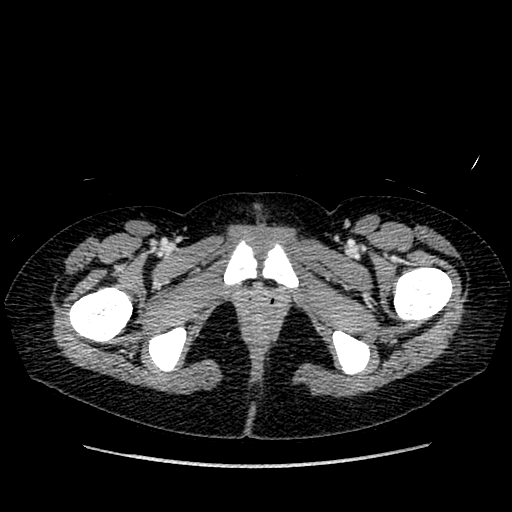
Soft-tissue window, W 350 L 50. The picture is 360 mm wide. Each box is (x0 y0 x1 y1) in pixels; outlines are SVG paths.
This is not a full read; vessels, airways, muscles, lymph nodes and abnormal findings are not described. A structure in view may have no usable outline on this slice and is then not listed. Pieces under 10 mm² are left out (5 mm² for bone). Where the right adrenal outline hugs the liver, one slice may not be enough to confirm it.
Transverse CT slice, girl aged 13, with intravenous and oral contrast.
Anatomy:
[{"structure": "right proximal femur", "location": ["(70 287 132 340)"]},
{"structure": "rectum", "location": ["(252 314 266 341)"]},
{"structure": "left proximal femur", "location": ["(394 268 451 319)"]},
{"structure": "other bones", "location": ["(149 327 186 371)", "(224 241 256 284)", "outline M276 244L281 248L285 254L298 280V284L295 287H288L278 282L274 278L265 277L262 274V271L265 267V261L268 257V252Z", "(332 330 370 374)"]},
{"structure": "skin surface", "location": ["outline M231 192H289L327 207L357 196H403L445 210L463 221L490 246L510 278L509 298L485 366L475 376L431 403L392 421L342 435L281 440L212 439L147 427L64 395L38 382L30 374L12 332L6 294L24 263L48 239L67 226L106 210L155 206L182 212L209 198Z"]}]